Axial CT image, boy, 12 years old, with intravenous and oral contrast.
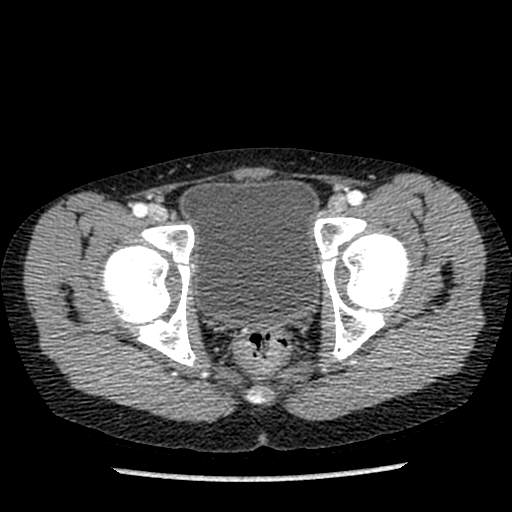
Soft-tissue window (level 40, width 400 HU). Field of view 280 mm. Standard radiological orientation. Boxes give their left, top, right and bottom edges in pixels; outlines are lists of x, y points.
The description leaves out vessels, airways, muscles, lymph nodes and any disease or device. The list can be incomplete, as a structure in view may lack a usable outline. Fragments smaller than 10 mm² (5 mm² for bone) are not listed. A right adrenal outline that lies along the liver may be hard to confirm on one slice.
Anatomy:
Right femoral head at outline (129, 247) (148, 249) (163, 258) (168, 265) (164, 285) (169, 294) (169, 302) (158, 315) (143, 321) (128, 321) (118, 316) (102, 289) (102, 275) (107, 262) (115, 253); 12.2 cm². The urinary bladder is at outline (279, 181) (302, 182) (312, 188) (317, 197) (311, 221) (318, 278) (317, 302) (299, 318) (282, 324) (240, 326) (206, 314) (200, 309) (195, 295) (196, 235) (182, 210) (184, 194) (202, 184); 50.9 cm². Rectum at outline (270, 327) (280, 327) (288, 333) (291, 342) (291, 354) (287, 364) (280, 371) (268, 379) (255, 381) (246, 377) (240, 371) (234, 361) (232, 348) (236, 338) (243, 331); 7.7 cm². Left femoral head at outline (371, 235) (383, 235) (395, 239) (405, 249) (411, 263) (409, 277) (397, 298) (389, 305) (376, 308) (363, 305) (349, 296) (350, 273) (343, 262) (344, 254) (355, 241); 11.6 cm². The other bones are at outline (182, 224) (189, 225) (194, 234) (193, 246) (186, 264) (190, 271) (185, 308) (186, 327) (190, 349) (195, 356) (191, 365) (176, 361) (138, 339) (139, 332) (156, 320) (159, 319) (166, 323) (170, 320) (177, 309) (182, 291) (181, 275) (178, 269) (178, 264) (181, 263) (174, 260) (170, 251) (160, 249) (141, 234) (144, 230) (154, 227); outline (328, 217) (351, 217) (365, 222) (365, 225) (351, 238) (337, 246) (337, 254) (333, 256) (336, 259) (333, 272) (334, 283) (340, 299) (346, 306) (384, 322) (380, 328) (342, 359) (332, 354) (332, 344) (336, 336) (334, 309) (321, 268) (324, 260) (314, 235) (315, 222). Skin surface: outline (256, 147) (301, 148) (406, 164) (469, 191) (488, 208) (510, 243) (510, 298) (489, 359) (468, 397) (448, 413) (410, 429) (338, 447) (296, 451) (261, 449) (246, 453) (202, 453) (166, 449) (117, 439) (58, 415) (40, 393) (22, 359) (1, 298) (1, 255) (16, 230) (46, 203) (94, 180) (175, 158).